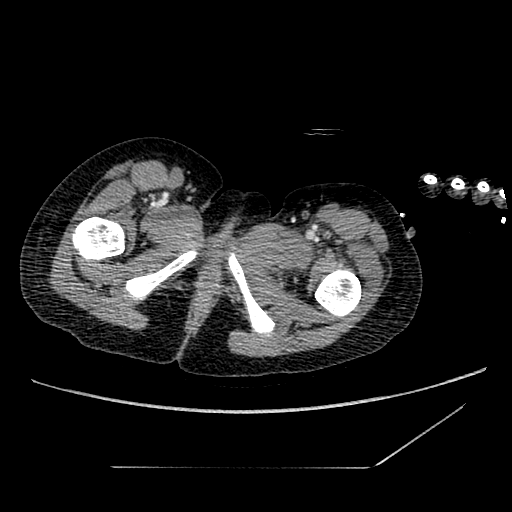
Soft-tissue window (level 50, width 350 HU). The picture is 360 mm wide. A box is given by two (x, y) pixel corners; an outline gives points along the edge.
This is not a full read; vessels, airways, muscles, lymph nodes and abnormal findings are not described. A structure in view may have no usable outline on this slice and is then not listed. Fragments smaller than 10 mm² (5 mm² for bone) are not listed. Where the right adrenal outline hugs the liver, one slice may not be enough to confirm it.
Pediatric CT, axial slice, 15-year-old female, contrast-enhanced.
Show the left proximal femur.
Outline (342, 270) (351, 273) (357, 278) (360, 285) (360, 296) (355, 306) (349, 312) (344, 315) (336, 315) (317, 301) (315, 292) (326, 277) (334, 272).
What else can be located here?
Right proximal femur: outline (94, 217) (103, 218) (119, 225) (124, 238) (124, 250) (121, 253) (108, 257) (88, 259) (75, 247) (72, 241) (75, 229) (83, 221)
Rectum: (197, 295)-(209, 311)
Other bones: outline (187, 251) (195, 252) (195, 256) (186, 264) (170, 274) (141, 298) (133, 296) (126, 289) (126, 284) (129, 280) (135, 277) (155, 273) (170, 264); outline (232, 254) (235, 256) (242, 269) (251, 296) (274, 323) (272, 329) (268, 332) (258, 332) (252, 326) (244, 295) (228, 263) (229, 258); (424, 175)-(436, 184); (451, 178)-(464, 189); (477, 182)-(489, 192)
Outer skin contour: outline (146, 137) (165, 138) (192, 149) (215, 167) (229, 188) (256, 192) (266, 198) (270, 202) (272, 216) (291, 192) (315, 184) (354, 183) (382, 195) (394, 207) (421, 269) (421, 293) (409, 323) (377, 351) (339, 365) (308, 373) (220, 378) (192, 375) (174, 365) (148, 363) (97, 351) (40, 319) (26, 302) (20, 285) (22, 247) (38, 210) (60, 182) (84, 161) (120, 142); outline (429, 174) (444, 178) (449, 176) (461, 176) (470, 180) (488, 180) (496, 186) (501, 193) (501, 201) (498, 204) (482, 205) (467, 199) (461, 199) (444, 194) (428, 195) (422, 190) (420, 182) (424, 176)